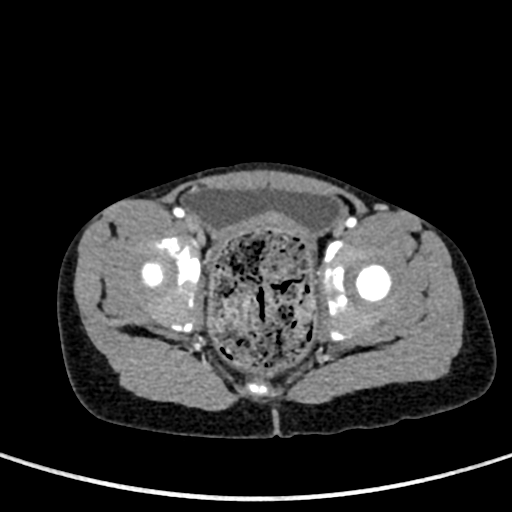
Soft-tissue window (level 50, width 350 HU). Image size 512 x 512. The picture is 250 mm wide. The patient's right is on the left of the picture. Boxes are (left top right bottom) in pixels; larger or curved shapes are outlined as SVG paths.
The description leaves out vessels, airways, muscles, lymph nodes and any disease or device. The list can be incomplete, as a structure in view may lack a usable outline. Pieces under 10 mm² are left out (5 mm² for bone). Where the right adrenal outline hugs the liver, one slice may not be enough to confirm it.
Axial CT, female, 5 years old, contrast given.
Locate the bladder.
Outline M214 186H271L322 192L338 197L343 207L339 218L320 234L311 233L277 213L263 214L216 231L198 220L181 202V196L189 191Z.
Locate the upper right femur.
At (141 262 162 286).
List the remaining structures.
- Rectum: outline M256 227L283 228L304 239L311 259L316 303L315 332L308 352L289 367L267 372L249 371L227 362L215 348L207 323L210 271L218 248L230 236Z
- Uterus with cervix: outline M266 215L280 216L298 226L303 230V233L300 234L291 229L274 225H255L243 229L239 228V226L244 223Z
- Upper left femur: (356 265 391 301)
- Remaining bones: outline M167 238L176 239L179 247V249L175 252L176 254L181 252L187 246L189 256L191 258H196L199 262V275L195 282L187 279L181 284L178 283V275L180 272L177 263V258L170 254L167 248H160L157 245Z; (184 324 191 332); (250 385 266 392); (325 241 341 261); (326 266 343 291); (329 294 346 314); (332 332 343 339)
- Body surface (skin): outline M246 161L283 162L323 172L409 210L445 233L469 265L491 327L496 367L488 388L474 400L430 417L377 429L277 439H205L154 433L109 423L87 410L76 396L66 373L57 319L59 271L73 237L96 213L130 194L206 168Z